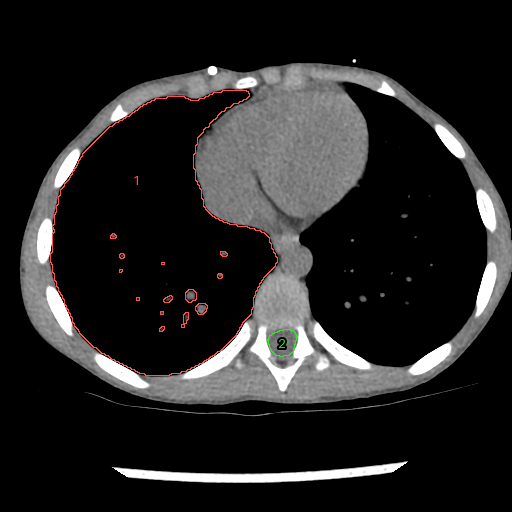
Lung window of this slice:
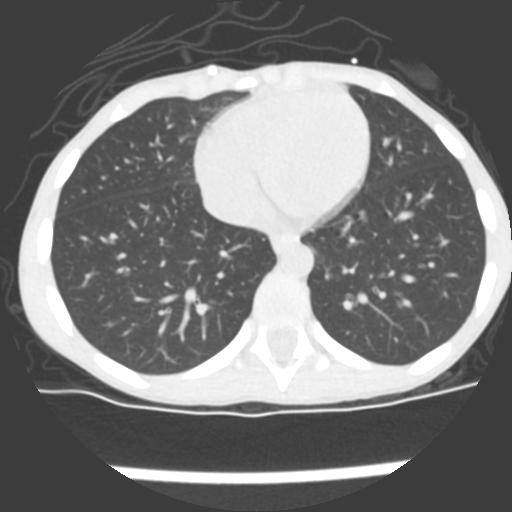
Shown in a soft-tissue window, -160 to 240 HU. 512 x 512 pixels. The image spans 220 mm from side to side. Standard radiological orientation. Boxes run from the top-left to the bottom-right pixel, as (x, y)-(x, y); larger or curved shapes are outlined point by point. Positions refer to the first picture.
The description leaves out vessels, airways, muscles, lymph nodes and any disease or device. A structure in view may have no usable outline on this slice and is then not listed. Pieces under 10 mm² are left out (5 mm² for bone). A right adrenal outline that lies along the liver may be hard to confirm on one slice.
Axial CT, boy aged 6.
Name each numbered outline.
1: right lung
2: spinal canal
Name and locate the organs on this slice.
- Spinal canal: outline (283, 329) (293, 330) (296, 334) (296, 340) (293, 351) (289, 355) (279, 356) (275, 355) (271, 351) (267, 339) (269, 335) (272, 333)
- Right lung: outline (222, 90) (246, 90) (249, 96) (222, 111) (197, 138) (193, 167) (203, 205) (224, 222) (264, 232) (269, 237) (277, 262) (259, 284) (251, 314) (220, 351) (180, 373) (145, 375) (101, 353) (72, 322) (56, 286) (50, 262) (58, 196) (82, 153) (115, 122) (155, 98) (184, 96) (197, 100); 77.1 cm²
- Left lung: outline (347, 83) (398, 100) (437, 135) (461, 163) (475, 193) (477, 211) (485, 229) (485, 266) (469, 316) (450, 339) (406, 365) (374, 363) (345, 347) (326, 332) (310, 306) (306, 277) (314, 265) (314, 256) (311, 249) (301, 242) (300, 236) (360, 186) (368, 164) (368, 122) (346, 90); 61.2 cm²
- Heart: outline (321, 86) (343, 93) (357, 107) (365, 123) (365, 160) (352, 186) (321, 214) (283, 226) (236, 223) (215, 215) (204, 202) (203, 187) (197, 174) (200, 147) (212, 129) (225, 117) (263, 94); 34.5 cm²
- Esophagus: (272, 233)-(292, 252)
- Bones: (37, 219)-(51, 263); outline (49, 286) (57, 292) (65, 307) (71, 323) (71, 334) (68, 334) (61, 327) (50, 309) (46, 297) (46, 289); (54, 149)-(79, 187); outline (97, 354) (104, 356) (127, 368) (136, 374) (147, 385) (145, 387) (136, 387) (110, 374) (104, 370) (95, 360); (111, 105)-(126, 120); outline (246, 323) (249, 327) (249, 338) (226, 365) (203, 376) (195, 378) (184, 377) (186, 373) (206, 362) (228, 346); (236, 78)-(255, 87); outline (262, 326) (265, 327) (266, 343) (270, 352) (268, 359) (273, 365) (278, 368) (287, 368) (293, 365) (298, 360) (297, 357) (294, 357) (293, 352) (298, 342) (297, 329) (299, 326) (303, 329) (313, 350) (310, 354) (306, 355) (303, 358) (284, 390) (281, 390) (279, 388) (278, 382) (263, 360) (251, 350) (251, 347) (256, 341) (258, 331); outline (316, 324) (318, 324) (325, 333) (338, 344) (367, 362) (369, 364) (369, 367) (365, 369) (357, 368) (338, 360) (315, 337) (314, 326); (317, 359)-(327, 369); (378, 82)-(393, 95); outline (445, 344) (449, 344) (450, 351) (439, 363) (420, 374) (413, 374) (410, 372) (410, 368) (420, 359); (436, 125)-(464, 157); outline (490, 262) (492, 262) (496, 268) (496, 277) (494, 285) (485, 307) (478, 315) (476, 315) (477, 297) (480, 284) (482, 281) (484, 271); (477, 190)-(495, 230)
- Skin surface: outline (296, 62) (347, 66) (377, 74) (392, 82) (463, 141) (510, 210) (510, 289) (463, 350) (430, 379) (403, 391) (367, 399) (317, 405) (180, 405) (146, 399) (119, 389) (49, 344) (32, 324) (24, 305) (20, 287) (20, 254) (28, 219) (40, 189) (62, 153) (111, 102) (143, 84) (196, 70) (206, 70) (210, 74) (219, 69) (242, 72)